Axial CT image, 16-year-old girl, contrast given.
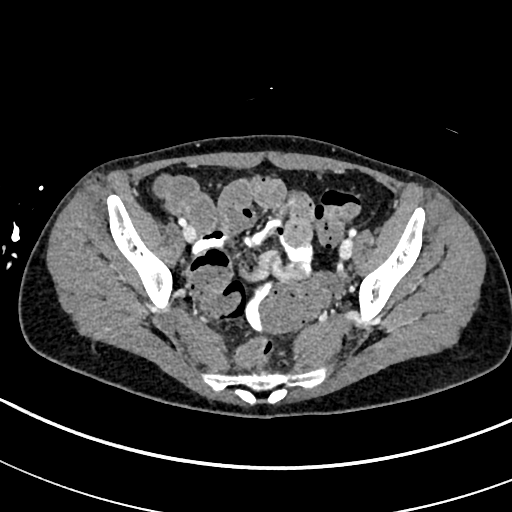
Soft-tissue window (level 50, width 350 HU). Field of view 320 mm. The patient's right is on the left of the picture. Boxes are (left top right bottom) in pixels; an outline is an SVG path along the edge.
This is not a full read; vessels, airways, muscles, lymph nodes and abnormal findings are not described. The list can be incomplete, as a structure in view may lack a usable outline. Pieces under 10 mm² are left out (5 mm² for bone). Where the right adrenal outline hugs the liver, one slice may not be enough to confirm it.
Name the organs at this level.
Large intestine and small intestine.
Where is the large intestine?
At (153 172 173 198); outline M214 246L223 249L228 254L249 294L243 317L220 324L208 323L199 317L194 309L186 279V265L190 258L197 252Z; (232 336 275 370); outline M319 270L343 272L346 275L345 283L334 299L316 317L298 329L283 334L266 332L259 307L271 288L279 281L307 280Z; (313 187 361 249).
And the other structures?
- Small intestine: outline M177 174L193 179L216 207L223 188L242 177H274L292 190L303 191L311 199V274L300 280L279 279L273 283L258 305L261 332H256L248 323L246 311L251 293L229 252L219 245H210L192 253L198 237L196 230L184 217L164 209L168 188Z
- Skeleton: outline M111 195H116L121 200L134 229L144 245L167 267L171 274V290L167 303L163 308L157 307L151 300L137 270L114 241L110 230L107 205V199Z; outline M320 369L324 370V377L319 383L311 387L296 385L292 388H287L286 394L281 399L273 403L268 401V398L273 392L284 388L285 384L283 382L259 391L250 385L241 382L229 383L222 389L216 390L204 379V376L206 375L237 377L254 375L267 376L276 374L284 376L290 373L300 374Z; (235 389 255 403); outline M420 207L424 211V222L419 253L412 266L394 286L383 307L371 319L366 321L360 310V285L368 274L379 267L391 255L412 214Z
- Outer skin contour: outline M248 134H291L322 140L426 176L446 190L483 229L510 276V356L478 379L398 405L321 417L240 419L150 401L61 367L39 355L28 344L20 327V282L28 255L68 191L93 168L110 160L194 140Z